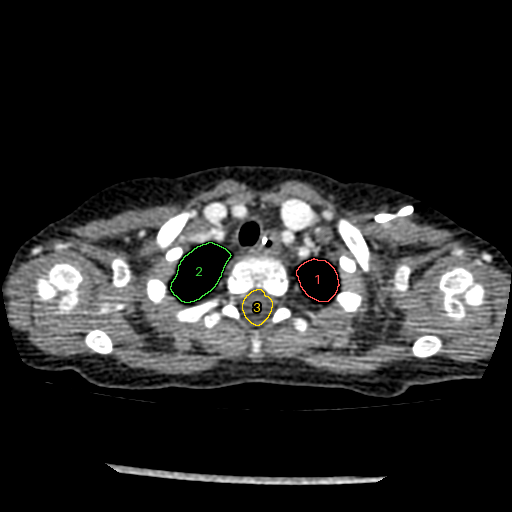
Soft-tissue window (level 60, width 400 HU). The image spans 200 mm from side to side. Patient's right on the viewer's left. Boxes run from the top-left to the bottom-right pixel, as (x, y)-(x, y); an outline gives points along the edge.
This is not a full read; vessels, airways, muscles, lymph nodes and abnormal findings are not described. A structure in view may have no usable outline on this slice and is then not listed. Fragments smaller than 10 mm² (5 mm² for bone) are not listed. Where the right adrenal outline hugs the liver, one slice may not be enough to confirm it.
Axial CT image, female aged 2, with intravenous and oral contrast.
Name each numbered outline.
1: left lung
2: right lung
3: spinal canal
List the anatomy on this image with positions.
- Right lung: (170, 242)-(231, 302)
- Spinal canal: (242, 289)-(272, 325)
- Esophagus: (261, 232)-(282, 252)
- Left lung: (296, 258)-(339, 301)
- Bones: outline (57, 264) (68, 264) (72, 266) (79, 272) (82, 278) (74, 289) (77, 292) (75, 295) (77, 298) (77, 302) (68, 309) (61, 309) (60, 302) (64, 297) (70, 293) (69, 290) (61, 290) (49, 281) (48, 283) (53, 288) (55, 293) (47, 299) (41, 299) (41, 296) (38, 293) (38, 285) (40, 280) (47, 281) (50, 278) (50, 270); (86, 329)-(111, 353); (112, 259)-(129, 286); (147, 279)-(164, 302); (157, 214)-(187, 245); (165, 247)-(182, 261); (180, 300)-(216, 321); (204, 314)-(219, 327); (223, 304)-(239, 317); (228, 259)-(287, 295); (272, 308)-(289, 322); (295, 318)-(305, 330); (338, 291)-(360, 311); (339, 256)-(355, 272); outline (342, 222) (347, 222) (358, 230) (363, 238) (368, 251) (366, 269) (364, 269) (361, 266) (355, 255) (344, 241) (340, 233) (340, 225); (396, 266)-(409, 290); (412, 336)-(440, 356); outline (455, 268) (462, 268) (470, 273) (472, 276) (471, 284) (468, 285) (464, 291) (460, 293) (455, 293) (452, 296) (463, 307) (464, 315) (459, 319) (456, 319) (448, 315) (449, 313) (444, 306) (445, 293) (439, 287) (442, 276) (446, 272) (450, 272); (465, 285)-(483, 305)
- Skin surface: outline (240, 164) (299, 168) (341, 180) (392, 188) (438, 210) (510, 258) (511, 282) (506, 305) (510, 311) (483, 368) (465, 379) (427, 385) (391, 397) (370, 397) (338, 389) (266, 383) (215, 389) (126, 391) (97, 385) (68, 373) (39, 369) (24, 358) (1, 309) (1, 305) (5, 305) (1, 274) (27, 240) (93, 194) (118, 182) (146, 176) (176, 176)